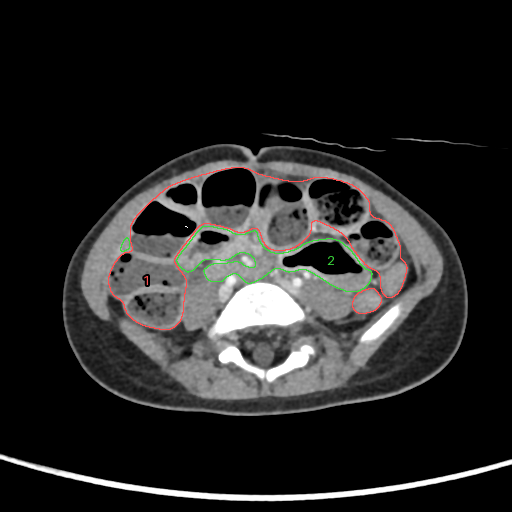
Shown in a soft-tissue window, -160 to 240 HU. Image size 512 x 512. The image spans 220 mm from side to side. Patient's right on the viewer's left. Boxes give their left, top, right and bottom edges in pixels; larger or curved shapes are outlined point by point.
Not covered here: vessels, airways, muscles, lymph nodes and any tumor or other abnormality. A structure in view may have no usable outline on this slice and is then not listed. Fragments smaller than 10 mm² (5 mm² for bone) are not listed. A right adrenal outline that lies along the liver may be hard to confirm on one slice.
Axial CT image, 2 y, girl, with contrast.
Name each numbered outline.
1: large intestine
2: small intestine
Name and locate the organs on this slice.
- Large intestine: outline (231, 167) (244, 167) (289, 181) (327, 177) (358, 188) (369, 201) (370, 213) (388, 222) (399, 242) (400, 257) (407, 268) (398, 293) (386, 297) (380, 288) (379, 274) (364, 264) (340, 232) (319, 221) (311, 223) (310, 233) (301, 243) (285, 250) (268, 248) (256, 228) (237, 232) (204, 223) (174, 259) (186, 279) (180, 321) (170, 329) (159, 329) (133, 320) (108, 284) (114, 262) (132, 249) (130, 225) (133, 219) (168, 186); left=352, top=288, right=381, bottom=313
- Small intestine: left=120, top=237, right=129, bottom=251; outline (202, 226) (223, 228) (236, 234) (255, 230) (262, 245) (275, 253) (293, 250) (312, 240) (336, 239) (371, 271) (371, 279) (358, 291) (345, 291) (305, 269) (288, 272) (275, 268) (251, 283) (235, 273) (222, 281) (210, 281) (203, 271) (210, 264) (238, 261) (253, 267) (255, 262) (249, 254) (240, 252) (225, 260) (205, 259) (188, 272) (182, 269) (176, 259)
- Bones: outline (254, 283) (268, 283) (282, 289) (298, 305) (303, 312) (303, 317) (286, 325) (275, 323) (255, 324) (223, 333) (213, 333) (218, 319) (230, 300) (242, 288); outline (304, 345) (308, 345) (313, 350) (313, 352) (308, 355) (308, 359) (305, 364) (280, 374) (271, 381) (269, 381) (265, 376) (260, 377) (256, 373) (243, 368) (233, 361) (222, 362) (219, 359) (219, 355) (221, 352) (229, 346) (233, 346) (239, 351) (241, 357) (248, 365) (262, 370) (265, 373) (268, 370) (281, 365) (292, 352) (299, 351) (301, 347); left=362, top=306, right=398, bottom=341
- Skin surface: outline (222, 144) (244, 147) (294, 144) (339, 154) (378, 175) (439, 224) (457, 252) (467, 290) (467, 316) (461, 341) (439, 372) (407, 391) (382, 399) (293, 414) (232, 416) (159, 409) (129, 401) (101, 386) (85, 371) (68, 341) (62, 307) (66, 272) (78, 245) (109, 207) (146, 175) (183, 154)